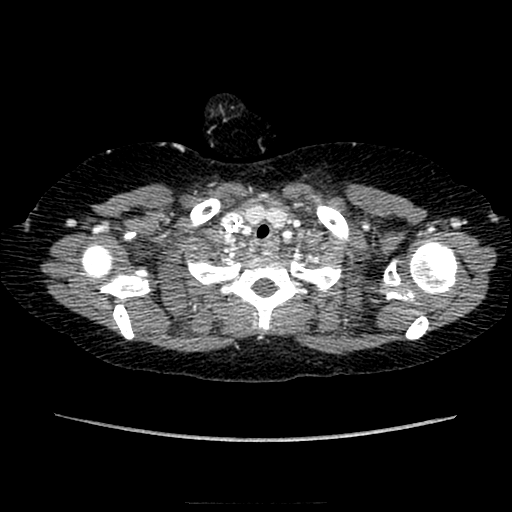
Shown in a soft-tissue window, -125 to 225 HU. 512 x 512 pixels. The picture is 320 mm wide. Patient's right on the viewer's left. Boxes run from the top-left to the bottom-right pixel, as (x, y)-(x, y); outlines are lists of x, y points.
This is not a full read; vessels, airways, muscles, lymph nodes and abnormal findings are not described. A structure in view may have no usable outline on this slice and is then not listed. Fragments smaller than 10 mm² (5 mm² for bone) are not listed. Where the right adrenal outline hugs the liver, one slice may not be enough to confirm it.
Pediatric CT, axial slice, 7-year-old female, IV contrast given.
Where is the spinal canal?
Outline (261, 279) (269, 279) (274, 283) (275, 289) (268, 296) (260, 296) (254, 290) (255, 283).
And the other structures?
- Esophagus: (260, 239)-(278, 254)
- Bones: outline (94, 246) (99, 246) (106, 250) (110, 257) (109, 268) (105, 273) (100, 276) (94, 276) (88, 273) (85, 269) (82, 260) (86, 251); outline (138, 270) (143, 270) (146, 274) (143, 276) (141, 275) (139, 277) (143, 281) (147, 280) (149, 290) (146, 293) (142, 295) (134, 295) (120, 298) (111, 293) (102, 292) (100, 289) (110, 282) (112, 282) (118, 276) (136, 275) (136, 272); outline (119, 304) (123, 306) (130, 320) (130, 325) (133, 333) (133, 336) (131, 338) (127, 338) (124, 336) (113, 317) (114, 308); outline (191, 263) (207, 263) (216, 267) (230, 267) (239, 263) (240, 267) (237, 272) (237, 276) (231, 279) (202, 283) (191, 274) (189, 270) (189, 264); outline (209, 199) (215, 199) (219, 203) (219, 208) (217, 212) (204, 222) (197, 222) (192, 220) (190, 215) (192, 209) (196, 205); outline (266, 267) (275, 269) (284, 268) (288, 276) (298, 283) (295, 288) (302, 288) (305, 291) (297, 291) (290, 298) (276, 305) (271, 310) (272, 314) (270, 315) (269, 326) (267, 329) (264, 329) (258, 325) (259, 315) (258, 310) (254, 305) (231, 291) (224, 293) (222, 288) (225, 286) (230, 287) (246, 270) (254, 271) (258, 268) with a hole (260, 277) (268, 277) (281, 288) (266, 298) (256, 295) (249, 288); outline (293, 261) (296, 261) (299, 264) (303, 264) (303, 266) (308, 269) (318, 269) (322, 267) (328, 267) (333, 270) (338, 269) (340, 271) (339, 277) (332, 285) (324, 291) (316, 283) (293, 275) (290, 271) (290, 264); outline (320, 206) (330, 207) (338, 211) (342, 215) (347, 225) (347, 234) (345, 236) (339, 238) (320, 221) (317, 214) (318, 208); outline (393, 261) (395, 261) (395, 270) (400, 280) (400, 282) (397, 285) (387, 284) (384, 281) (385, 270); (387, 291)-(407, 299); outline (421, 316) (423, 316) (427, 320) (427, 328) (417, 338) (411, 339) (407, 337) (406, 332) (409, 327) (417, 318); outline (430, 242) (438, 243) (442, 247) (450, 250) (456, 262) (455, 264) (457, 267) (455, 269) (454, 282) (445, 291) (430, 292) (424, 290) (418, 285) (411, 283) (409, 278) (409, 267) (413, 254) (421, 246)
- Skin surface: outline (223, 93) (237, 97) (266, 120) (273, 129) (275, 144) (280, 150) (328, 142) (363, 142) (402, 148) (432, 160) (454, 179) (480, 193) (510, 222) (510, 297) (500, 318) (465, 345) (406, 369) (275, 382) (218, 382) (117, 367) (88, 353) (25, 310) (1, 284) (1, 231) (22, 220) (54, 183) (95, 154) (149, 141) (200, 147) (206, 105) (211, 98)